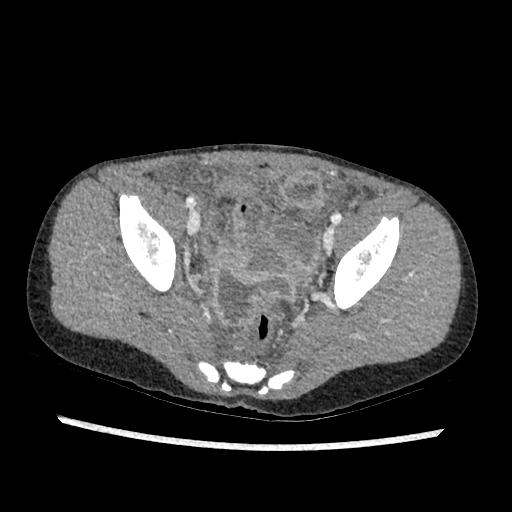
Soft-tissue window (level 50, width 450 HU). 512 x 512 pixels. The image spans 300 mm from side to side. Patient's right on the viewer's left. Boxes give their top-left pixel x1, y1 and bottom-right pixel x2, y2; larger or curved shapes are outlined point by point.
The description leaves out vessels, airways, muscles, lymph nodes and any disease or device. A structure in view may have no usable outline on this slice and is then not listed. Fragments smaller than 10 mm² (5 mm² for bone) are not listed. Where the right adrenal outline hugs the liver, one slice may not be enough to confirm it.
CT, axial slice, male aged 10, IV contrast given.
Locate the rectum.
At x1=255 y1=311 x2=271 y2=348.
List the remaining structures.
Small intestine: outline [230, 177, 253, 183, 258, 193, 278, 211, 311, 227, 318, 240, 315, 265, 297, 279, 295, 299, 292, 302, 261, 299, 252, 319, 243, 325, 230, 325, 218, 317, 213, 304, 212, 273, 201, 250, 201, 234, 208, 207, 216, 207, 218, 225, 222, 230, 232, 212, 233, 203, 227, 195, 214, 196, 216, 186]; x1=281 y1=170 x2=325 y2=208
Large intestine: x1=259 y1=302 x2=269 y2=309
Skeleton: outline [122, 194, 128, 197, 137, 196, 142, 207, 172, 238, 176, 253, 174, 276, 171, 285, 164, 291, 156, 289, 140, 273, 125, 250, 119, 223, 119, 200]; x1=198 y1=362 x2=218 y2=382; x1=222 y1=383 x2=230 y2=391; x1=224 y1=362 x2=265 y2=383; outline [288, 370, 291, 370, 293, 372, 293, 375, 288, 381, 283, 383, 279, 389, 272, 388, 268, 385, 270, 378]; outline [384, 216, 388, 219, 396, 217, 399, 224, 398, 245, 392, 261, 380, 279, 353, 305, 341, 308, 336, 304, 333, 293, 337, 266, 344, 255, 367, 236]
Outer skin contour: outline [233, 143, 278, 144, 324, 152, 413, 184, 435, 199, 459, 228, 475, 273, 477, 314, 473, 333, 462, 353, 445, 369, 415, 385, 337, 411, 303, 417, 277, 417, 178, 399, 79, 367, 55, 354, 32, 324, 26, 284, 36, 236, 61, 189, 79, 173, 107, 160]